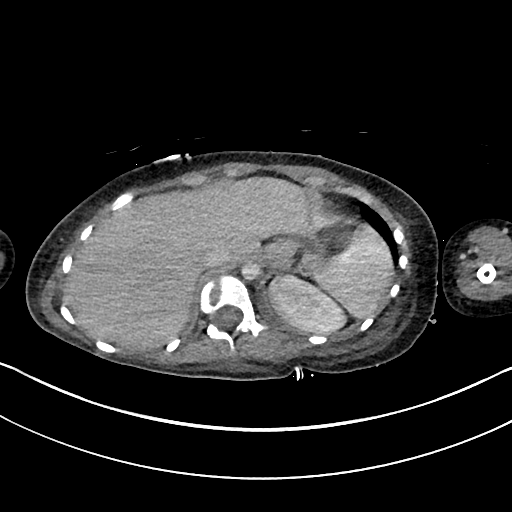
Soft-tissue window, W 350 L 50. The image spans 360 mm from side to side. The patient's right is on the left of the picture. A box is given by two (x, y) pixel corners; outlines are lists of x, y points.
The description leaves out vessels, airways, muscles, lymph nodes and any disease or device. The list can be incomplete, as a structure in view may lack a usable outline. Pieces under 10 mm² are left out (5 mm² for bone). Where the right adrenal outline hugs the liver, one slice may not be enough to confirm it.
Axial CT image, girl aged 16, with contrast.
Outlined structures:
- Spinal canal: (213, 306)-(242, 329)
- Left lung: outline (365, 206) (372, 210) (387, 225) (389, 232) (391, 234) (393, 244) (391, 246) (381, 233) (363, 215) (362, 209)
- Esophagus: (264, 241)-(293, 264)
- Liver: outline (252, 176) (275, 178) (309, 188) (320, 194) (335, 210) (355, 216) (358, 222) (354, 225) (334, 224) (313, 234) (290, 232) (274, 235) (264, 239) (255, 253) (239, 260) (232, 259) (227, 247) (211, 249) (203, 258) (205, 270) (197, 277) (191, 309) (183, 329) (173, 340) (155, 349) (137, 351) (108, 343) (88, 334) (78, 325) (64, 301) (64, 290) (76, 255) (101, 223) (125, 206) (144, 198)
- Spleen: outline (362, 223) (370, 226) (383, 240) (393, 266) (391, 286) (384, 306) (375, 315) (364, 319) (351, 314) (308, 274) (301, 263) (303, 256) (308, 253) (328, 258) (340, 254) (351, 243) (355, 230)
- Stomach: (300, 236)-(317, 251)
- Left kidney: outline (280, 274) (299, 278) (332, 298) (346, 315) (344, 325) (333, 333) (320, 334) (303, 331) (283, 321) (274, 312) (268, 299) (270, 284)
- Bones: (61, 307)-(74, 323); (62, 257)-(71, 272); (81, 226)-(91, 239); (97, 341)-(114, 352); (113, 195)-(131, 209); (167, 339)-(179, 351); outline (225, 276) (235, 278) (242, 283) (246, 289) (247, 296) (253, 310) (254, 319) (258, 324) (262, 326) (256, 335) (254, 335) (249, 328) (246, 331) (243, 331) (241, 328) (237, 329) (244, 315) (242, 310) (236, 305) (225, 303) (209, 312) (205, 312) (202, 309) (201, 293) (203, 288) (209, 282) (213, 284) (208, 294) (208, 302) (212, 307) (214, 307) (220, 300) (222, 294) (221, 282) (222, 278); outline (210, 324) (213, 325) (218, 331) (226, 333) (231, 338) (232, 343) (230, 344) (229, 341) (224, 338) (210, 337) (207, 332) (208, 326); (309, 336)-(325, 343); (361, 319)-(372, 330); (390, 285)-(398, 295); (394, 229)-(402, 243); (400, 256)-(406, 267); (476, 263)-(496, 283)
- Skin surface: (1, 232)-(15, 285); outline (222, 150) (315, 154) (387, 180) (408, 194) (427, 215) (439, 243) (439, 267) (447, 242) (463, 226) (487, 218) (511, 222) (511, 313) (473, 317) (457, 311) (447, 301) (443, 279) (438, 275) (430, 322) (414, 343) (391, 361) (346, 373) (319, 373) (298, 363) (286, 377) (249, 381) (177, 377) (120, 365) (59, 339) (35, 321) (26, 300) (28, 269) (45, 238) (72, 209) (106, 183) (139, 166) (176, 154)